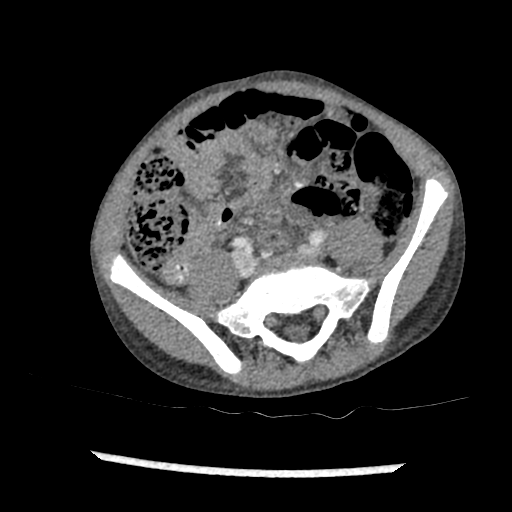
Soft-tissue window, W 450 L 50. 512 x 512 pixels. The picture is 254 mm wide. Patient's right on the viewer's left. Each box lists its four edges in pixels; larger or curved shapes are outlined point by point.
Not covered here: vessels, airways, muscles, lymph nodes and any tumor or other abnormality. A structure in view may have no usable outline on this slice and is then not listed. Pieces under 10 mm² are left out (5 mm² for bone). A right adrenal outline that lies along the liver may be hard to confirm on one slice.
Axial CT image, 9-year-old male, IV contrast given.
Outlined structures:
Small intestine: outline (246, 87) (329, 100) (351, 108) (371, 121) (357, 135) (351, 149) (353, 180) (361, 191) (365, 217) (340, 221) (343, 203) (336, 191) (317, 183) (296, 185) (285, 196) (282, 215) (292, 226) (310, 231) (304, 242) (283, 251) (260, 251) (249, 235) (237, 234) (200, 256) (192, 265) (183, 287) (164, 285) (157, 275) (186, 244) (194, 228) (194, 215) (183, 193) (187, 185) (186, 172) (161, 140) (196, 113) (229, 93)
Large intestine: outline (157, 144) (163, 146) (183, 170) (185, 186) (181, 195) (191, 212) (192, 228) (179, 251) (158, 272) (151, 274) (135, 263) (126, 243) (125, 223) (134, 172) (144, 156); outline (303, 185) (322, 186) (337, 194) (341, 202) (341, 211) (338, 219) (334, 223) (320, 229) (306, 229) (292, 224) (285, 218) (284, 208) (288, 195) (293, 189); outline (371, 129) (380, 130) (388, 137) (405, 158) (415, 177) (411, 219) (403, 233) (393, 241) (384, 241) (375, 234) (372, 222) (366, 215) (362, 190) (354, 176) (355, 143) (362, 133)
Bones: outline (118, 255) (157, 294) (182, 310) (202, 319) (238, 359) (240, 369) (236, 373) (229, 373) (222, 369) (206, 347) (177, 319) (126, 287) (112, 281) (110, 278) (111, 267); outline (308, 266) (326, 269) (342, 278) (364, 280) (368, 288) (351, 314) (337, 320) (327, 339) (309, 359) (299, 361) (266, 345) (259, 335) (245, 337) (233, 333) (218, 321) (218, 313) (234, 304) (258, 278) with a hole (317, 303) (324, 303) (329, 313) (317, 335) (302, 344) (278, 338) (262, 323) (264, 316) (272, 311) (294, 313); outline (429, 179) (434, 179) (440, 183) (447, 192) (447, 196) (437, 210) (399, 280) (391, 305) (385, 338) (381, 341) (373, 342) (368, 338) (368, 333) (382, 282) (412, 239) (423, 204) (426, 181)
Skin surface: outline (277, 70) (310, 74) (347, 90) (419, 134) (442, 155) (457, 182) (463, 208) (465, 250) (461, 278) (451, 307) (433, 332) (400, 355) (355, 379) (310, 393) (277, 398) (249, 398) (200, 391) (153, 372) (123, 343) (110, 322) (94, 278) (90, 252) (92, 229) (104, 194) (116, 172) (147, 132) (172, 107) (203, 88)